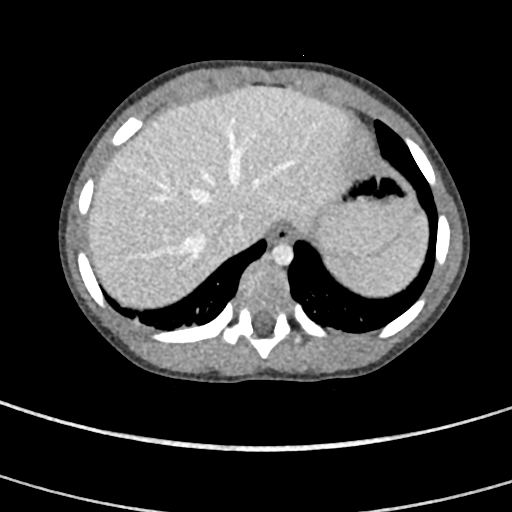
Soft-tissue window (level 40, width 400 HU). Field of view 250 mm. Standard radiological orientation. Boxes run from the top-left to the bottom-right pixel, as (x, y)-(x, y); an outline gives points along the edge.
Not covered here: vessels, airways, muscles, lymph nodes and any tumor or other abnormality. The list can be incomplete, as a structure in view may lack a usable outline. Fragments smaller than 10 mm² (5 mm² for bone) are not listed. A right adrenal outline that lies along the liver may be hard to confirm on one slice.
Pediatric CT, axial slice, boy aged 4, contrast given.
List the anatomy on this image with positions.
[{"structure": "liver", "location": ["outline (246, 86) (299, 92) (341, 111) (350, 123) (341, 159) (342, 182) (317, 211) (307, 232) (300, 232) (289, 219) (276, 219) (262, 236) (229, 255) (182, 296) (153, 306) (131, 306) (118, 301) (96, 272) (89, 241) (92, 203) (109, 161) (146, 122) (156, 116)"]},
{"structure": "right lung", "location": ["outline (262, 241) (265, 245) (264, 249) (241, 270) (233, 294) (214, 317) (207, 321) (197, 319) (185, 321) (183, 317) (174, 317) (169, 321) (170, 324) (178, 320) (180, 322) (171, 327) (161, 327) (158, 319) (153, 322) (146, 322) (143, 319) (142, 316) (149, 312) (169, 309) (185, 300) (224, 263) with a hole (197, 305) (201, 311) (209, 305) (210, 310) (203, 316) (194, 316) (193, 309)"]},
{"structure": "spinal canal", "location": ["(252, 306)-(275, 333)"]},
{"structure": "esophagus", "location": ["(271, 224)-(293, 243)"]},
{"structure": "left lung", "location": ["outline (379, 122) (405, 145) (429, 187) (436, 216) (433, 257) (423, 288) (404, 311) (378, 327) (350, 331) (312, 318) (304, 305) (294, 298) (288, 271) (296, 257) (294, 248) (302, 242) (317, 255) (326, 274) (340, 288) (362, 300) (389, 300) (405, 292) (420, 275) (430, 249) (430, 218) (420, 202) (418, 190) (383, 154) (376, 132)"]},
{"structure": "stomach", "location": ["outline (378, 168) (390, 171) (407, 186) (416, 209) (393, 241) (382, 250) (361, 257) (328, 253) (320, 246) (313, 232) (319, 212) (349, 179)"]},
{"structure": "spleen", "location": ["outline (419, 209) (423, 210) (427, 221) (425, 252) (419, 269) (402, 288) (387, 295) (369, 296) (350, 288) (332, 273) (326, 263) (328, 256) (362, 259) (384, 251) (399, 237)"]},
{"structure": "heart", "location": ["(349, 131)-(376, 161)"]},
{"structure": "skeleton", "location": ["(78, 180)-(93, 213)", "outline (81, 253) (86, 257) (95, 280) (97, 282) (101, 292) (102, 305) (99, 304) (92, 297) (82, 279) (78, 263) (78, 257)", "outline (132, 117) (140, 121) (141, 126) (125, 141) (117, 145) (115, 144) (112, 140) (116, 132)", "outline (229, 303) (232, 308) (231, 318) (215, 336) (193, 342) (165, 342) (154, 337) (156, 335) (166, 332) (172, 332) (207, 324) (215, 319)", "outline (244, 309) (246, 309) (249, 312) (250, 316) (252, 332) (249, 337) (251, 339) (273, 338) (275, 336) (274, 329) (278, 316) (282, 313) (285, 316) (286, 322) (289, 327) (289, 331) (269, 351) (266, 357) (264, 358) (260, 355) (250, 340) (243, 334) (240, 334) (234, 343) (230, 343) (224, 339) (224, 332) (226, 329) (232, 328) (239, 322) (240, 313)", "(295, 305)-(324, 336)", "outline (421, 300) (423, 301) (421, 309) (409, 323) (391, 335) (385, 337) (382, 337) (380, 335) (388, 324)", "outline (407, 140) (410, 140) (416, 144) (427, 158) (434, 173) (433, 183) (431, 183) (425, 177) (418, 166) (412, 155)", "(436, 216)-(449, 263)"]},
{"structure": "outer skin contour", "location": ["outline (220, 59) (321, 62) (365, 78) (387, 92) (413, 116) (437, 150) (455, 184) (469, 232) (468, 260) (459, 287) (440, 317) (417, 341) (370, 373) (319, 382) (242, 383) (202, 383) (157, 375) (136, 365) (113, 347) (85, 316) (68, 286) (58, 243) (60, 210) (72, 173) (92, 137) (116, 107) (147, 81) (184, 64)"]}]